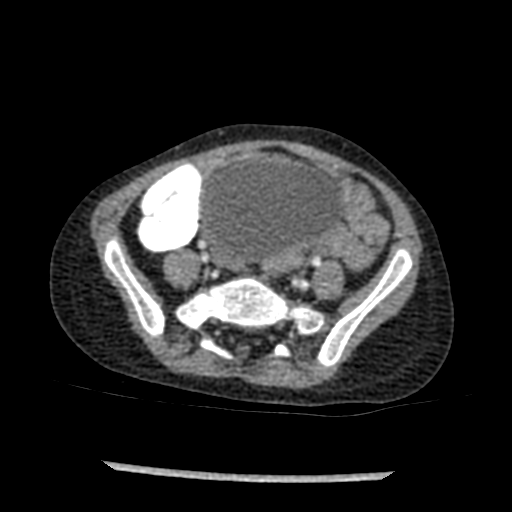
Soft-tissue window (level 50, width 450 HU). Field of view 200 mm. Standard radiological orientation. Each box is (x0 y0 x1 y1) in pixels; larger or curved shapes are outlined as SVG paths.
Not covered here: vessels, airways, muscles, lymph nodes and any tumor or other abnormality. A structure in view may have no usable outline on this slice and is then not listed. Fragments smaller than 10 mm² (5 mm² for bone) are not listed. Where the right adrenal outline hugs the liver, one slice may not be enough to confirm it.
Axial CT image, 2-year-old female, IV and oral contrast given.
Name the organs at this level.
Small intestine, large intestine and urinary bladder.
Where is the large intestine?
Outline M359 181L363 182L374 196V209L381 211L389 221L386 240L369 265L352 269L338 254H316L279 278H271L261 272L260 265L279 250L320 238L333 230L339 224L344 208L354 197Z; about 7.3 cm² on this slice.
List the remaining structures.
- Small intestine: outline M189 162L198 169L201 176L195 232L183 245L164 251H153L147 248L138 236V225L144 215L140 206L141 198L163 175Z; about 6.5 cm² on this slice
- Urinary bladder: outline M266 158L306 165L325 175L339 193L341 214L330 228L314 237L278 247L256 260L236 259L222 251L206 225L201 193L206 182L221 170Z; about 16.4 cm² on this slice
- Skeleton: outline M112 240H115L118 244L125 257V263L136 281L159 306L164 318L162 331L160 333L152 335L144 328L134 303L126 289L120 281L114 278L113 272L106 263L104 259L106 245Z; outline M248 278L260 283L285 302L287 307L285 317L273 323L242 325L211 315L196 328L190 327L178 317V309L188 300L201 293L208 296L213 288Z; (201 340 231 358); (276 346 286 355); (289 307 323 333); outline M401 249L407 252L412 263L408 271L361 319L350 334L339 358L331 365L322 363L318 358L319 353L336 323L367 298L383 277L396 252Z
- Outer skin contour: outline M232 124H293L338 134L372 154L421 205L433 225L447 269L453 300V335L441 366L419 390L402 399L371 405L288 407L244 403L123 377L91 359L66 334L50 297V260L58 235L78 203L111 176L189 138Z